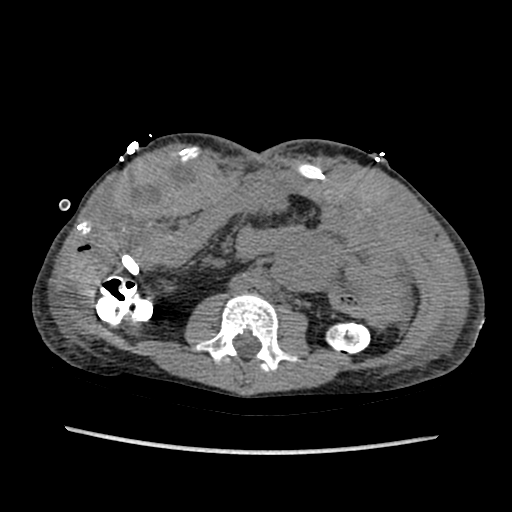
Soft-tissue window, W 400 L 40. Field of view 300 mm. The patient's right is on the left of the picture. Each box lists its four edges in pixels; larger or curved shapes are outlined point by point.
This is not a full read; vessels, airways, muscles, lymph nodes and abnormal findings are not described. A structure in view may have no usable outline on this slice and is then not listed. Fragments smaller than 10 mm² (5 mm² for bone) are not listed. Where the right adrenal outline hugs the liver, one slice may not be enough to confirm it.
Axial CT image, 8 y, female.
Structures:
- Large intestine: left=96, top=274, right=153, bottom=324; left=325, top=322, right=369, bottom=353
- Small intestine: outline (256, 180) (291, 182) (308, 188) (348, 210) (375, 230) (399, 255) (403, 266) (407, 302) (402, 321) (379, 329) (337, 312) (329, 304) (326, 293) (293, 292) (284, 288) (269, 273) (273, 259) (270, 254) (262, 254) (249, 262) (236, 258) (236, 237) (243, 225) (257, 229) (303, 224) (312, 230) (320, 225) (319, 206) (295, 193) (288, 195) (288, 207) (282, 213) (234, 214) (175, 269) (145, 272) (130, 256) (157, 236) (191, 224) (243, 183)
- Skeleton: outline (239, 296) (259, 298) (268, 303) (275, 313) (277, 346) (290, 358) (280, 359) (273, 369) (263, 368) (262, 365) (266, 362) (257, 355) (262, 348) (262, 343) (251, 329) (244, 328) (232, 338) (234, 355) (225, 354) (216, 359) (207, 349) (197, 347) (200, 343) (217, 336) (222, 328) (222, 316) (227, 304)
- Outer skin contour: outline (180, 132) (212, 134) (255, 150) (302, 138) (331, 140) (359, 148) (396, 171) (451, 225) (467, 247) (479, 273) (485, 315) (468, 355) (446, 375) (396, 391) (359, 395) (267, 396) (259, 399) (232, 397) (134, 375) (96, 375) (63, 361) (40, 336) (32, 313) (34, 285) (54, 239) (74, 215) (81, 198) (124, 153) (132, 154) (155, 138)